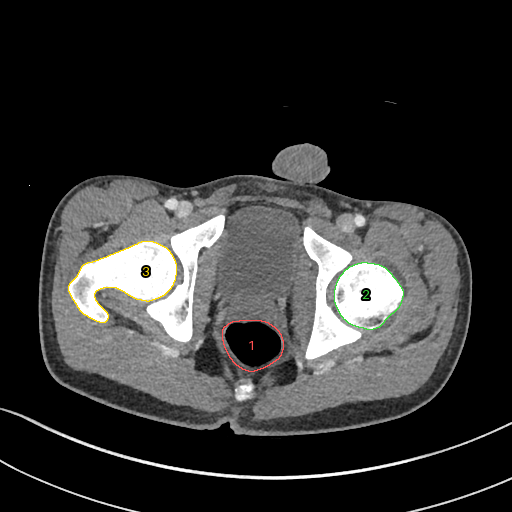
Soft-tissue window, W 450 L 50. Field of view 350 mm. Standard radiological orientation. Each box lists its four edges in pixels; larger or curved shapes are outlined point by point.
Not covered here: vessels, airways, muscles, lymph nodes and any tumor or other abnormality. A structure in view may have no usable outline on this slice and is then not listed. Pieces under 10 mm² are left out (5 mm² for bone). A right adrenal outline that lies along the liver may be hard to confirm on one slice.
Transverse CT slice, 16-year-old boy, with contrast.
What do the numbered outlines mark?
1: rectum
2: head of the left femur
3: upper right femur
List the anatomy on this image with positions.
- Upper right femur: outline (141, 241) (156, 242) (172, 254) (176, 263) (176, 275) (171, 288) (164, 295) (146, 301) (136, 299) (115, 287) (104, 287) (97, 290) (94, 296) (107, 312) (107, 320) (99, 322) (83, 314) (68, 291) (69, 283) (81, 266); area 23.4 cm²
- Bladder: outline (250, 205) (286, 210) (293, 213) (299, 222) (300, 241) (293, 281) (289, 290) (278, 297) (240, 297) (223, 294) (218, 289) (219, 265) (228, 222) (235, 211); area 30.9 cm²
- Rectum: outline (239, 320) (261, 320) (274, 326) (281, 334) (283, 340) (283, 349) (279, 358) (269, 365) (254, 371) (242, 369) (236, 365) (224, 347) (222, 329) (228, 323); area 11.8 cm²
- Head of the left femur: outline (361, 262) (385, 267) (403, 290) (399, 307) (379, 327) (373, 329) (348, 323) (340, 315) (334, 302) (334, 289) (339, 276) (349, 266); area 16.7 cm²
- Remaining bones: outline (218, 215) (223, 217) (221, 234) (210, 246) (201, 247) (197, 254) (197, 270) (191, 306) (191, 336) (186, 341) (179, 341) (168, 334) (161, 323) (148, 313) (147, 308) (153, 300) (167, 293) (170, 294) (184, 280) (184, 269) (172, 249) (171, 238); left=236, top=379, right=254, bottom=399; outline (306, 228) (310, 228) (319, 236) (350, 254) (351, 260) (348, 266) (341, 272) (339, 271) (327, 285) (325, 299) (337, 317) (342, 322) (345, 321) (354, 326) (360, 334) (356, 340) (312, 359) (306, 356) (306, 350) (314, 324) (318, 264) (309, 256) (304, 246) (304, 230)
- Body surface (skin): outline (298, 144) (309, 144) (323, 152) (327, 160) (325, 183) (335, 192) (360, 200) (385, 200) (419, 206) (445, 219) (461, 238) (471, 268) (469, 324) (457, 362) (435, 396) (414, 411) (384, 423) (329, 435) (270, 439) (239, 435) (225, 427) (191, 431) (155, 423) (71, 391) (52, 376) (44, 362) (38, 327) (40, 267) (50, 219) (72, 188) (91, 178) (109, 175) (134, 176) (178, 187) (197, 186) (240, 174) (262, 176) (271, 170) (280, 152)